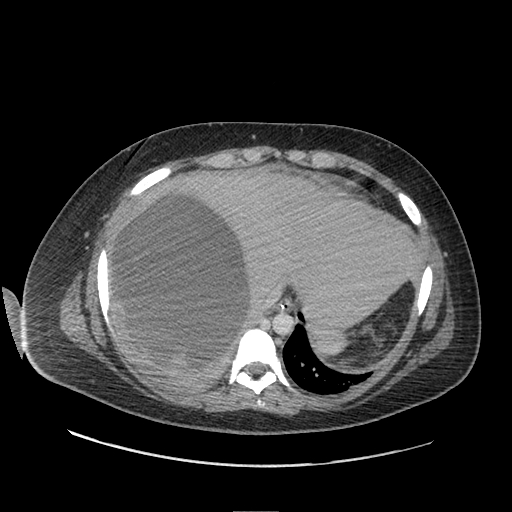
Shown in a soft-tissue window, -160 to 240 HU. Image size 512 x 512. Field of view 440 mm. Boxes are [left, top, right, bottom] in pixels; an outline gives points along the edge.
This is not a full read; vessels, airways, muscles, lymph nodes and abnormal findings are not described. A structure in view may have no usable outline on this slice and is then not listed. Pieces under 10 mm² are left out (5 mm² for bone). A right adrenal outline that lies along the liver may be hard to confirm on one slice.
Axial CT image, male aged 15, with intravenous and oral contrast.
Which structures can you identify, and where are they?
- Liver: outline 189,173 288,173 308,178 358,204 378,220 403,230 413,241 419,259 417,287 406,280 365,318 318,339 311,331 296,290 288,283 244,330 227,368 211,386 194,393 164,391 134,364 120,345 110,302 109,250 114,229 134,199 162,182; 334.5 cm²
- Spinal canal: [248, 361, 264, 375]
- Esophagus: [276, 296, 293, 312]; 1.8 cm²
- Left lung: outline 297,326 303,327 311,350 325,366 342,374 362,375 364,378 337,393 315,393 298,385 288,373 282,356 284,345; 18.4 cm²
- Stomach: [313, 335, 348, 355]; 3.7 cm²
- Bones: [97, 251, 108, 320]; outline 162,168 169,170 168,174 165,177 137,194 132,193 134,187 143,178; outline 254,329 265,332 272,340 275,356 280,364 281,372 288,384 287,385 280,381 276,376 275,381 264,387 259,393 256,393 251,388 236,380 230,382 232,363 236,358 240,340 246,332 with a hole 252,361 268,363 275,372 267,372 258,381 251,380 243,372 237,373 242,366; outline 400,194 406,196 417,208 420,216 420,220 418,223 414,223 406,213 400,201; outline 428,267 431,270 432,282 425,305 422,311 419,313 417,305 419,289 423,273
- Skin surface: outline 205,122 345,126 396,144 428,170 459,222 479,292 479,349 470,371 460,383 431,401 365,425 319,433 231,435 185,429 131,415 58,385 32,367 14,339 4,295 8,292 17,294 22,290 32,258 63,206 95,170 124,148 164,130